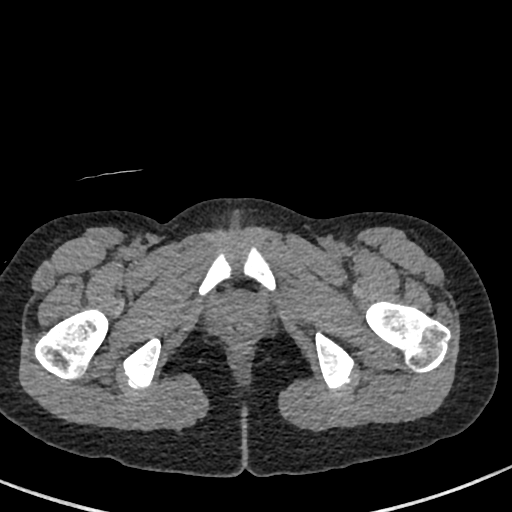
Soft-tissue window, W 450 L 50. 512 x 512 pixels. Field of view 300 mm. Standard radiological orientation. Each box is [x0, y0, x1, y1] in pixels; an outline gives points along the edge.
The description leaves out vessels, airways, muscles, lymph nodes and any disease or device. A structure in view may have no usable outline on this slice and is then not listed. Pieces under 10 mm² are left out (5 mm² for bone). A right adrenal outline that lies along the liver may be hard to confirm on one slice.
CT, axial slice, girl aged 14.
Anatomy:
The right proximal femur is at outline 89,309 99,310 106,316 108,329 105,337 92,355 83,375 75,379 63,379 53,375 36,358 34,354 36,343 56,324. The rectum is at outline 232,320 243,320 251,323 255,327 255,332 251,342 244,348 236,349 232,347 226,338 224,332 225,325. Left proximal femur at outline 377,301 394,302 417,308 450,329 451,335 444,357 437,367 422,373 413,371 406,364 403,350 387,342 371,329 366,321 365,313. The other bones are at outline 153,338 156,338 160,343 160,351 153,375 148,385 144,387 134,388 128,383 129,378 125,373 123,363 130,355; outline 221,254 223,255 230,267 229,276 220,280 204,294 201,294 199,288 212,264; outline 252,248 254,248 259,253 267,264 275,282 275,287 273,289 269,289 256,278 244,272 245,263; outline 318,332 340,347 353,361 353,365 348,376 349,381 345,382 339,387 329,387 322,374 315,339 315,336. Outer skin contour: outline 218,198 266,200 319,218 361,212 404,214 424,220 446,234 476,270 495,321 499,359 497,380 489,401 477,418 461,432 417,451 340,469 271,477 248,473 200,477 146,471 68,453 40,441 2,417 0,273 22,243 36,229 62,216 121,210 166,220 195,204.